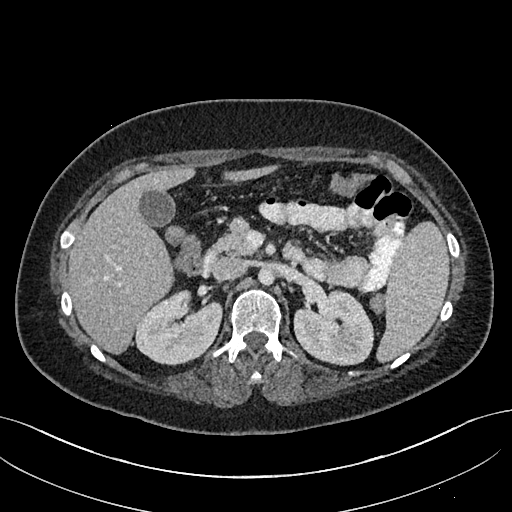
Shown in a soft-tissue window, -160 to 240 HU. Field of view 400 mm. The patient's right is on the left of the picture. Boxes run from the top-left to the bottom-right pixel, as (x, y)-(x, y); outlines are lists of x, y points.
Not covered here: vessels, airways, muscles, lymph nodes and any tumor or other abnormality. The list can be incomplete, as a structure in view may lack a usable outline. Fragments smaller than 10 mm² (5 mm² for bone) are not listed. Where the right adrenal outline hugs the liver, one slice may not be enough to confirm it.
Transverse CT slice, boy aged 16, with contrast.
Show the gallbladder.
At (136, 188)-(175, 227).
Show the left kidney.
Outline (335, 290) (349, 294) (359, 303) (373, 331) (373, 341) (368, 355) (363, 361) (354, 365) (337, 365) (311, 355) (298, 341) (294, 329) (294, 315) (300, 309) (312, 310) (340, 326) (342, 320) (328, 299) (328, 295).
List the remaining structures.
Vertebral canal: (247, 333)-(264, 348)
Liver: outline (175, 168) (191, 168) (194, 173) (169, 188) (144, 187) (134, 205) (140, 220) (157, 234) (165, 246) (173, 282) (169, 290) (141, 316) (127, 347) (115, 354) (102, 347) (78, 319) (69, 282) (72, 249) (90, 216) (113, 192) (143, 175); outline (268, 166) (277, 167) (269, 173) (251, 179) (229, 180) (223, 176) (224, 173) (228, 171) (243, 171)
Spleen: outline (425, 221) (437, 227) (447, 251) (448, 278) (443, 300) (426, 333) (405, 351) (381, 362) (376, 353) (386, 329) (388, 280) (406, 237)
Pancreas: (226, 217)-(257, 256)
Duodenum: outline (221, 237) (224, 238) (225, 249) (217, 256) (213, 267) (208, 276) (205, 278) (202, 276) (204, 271) (204, 254) (206, 250) (216, 243)
Small bowel: outline (379, 173) (386, 175) (397, 190) (413, 201) (413, 209) (405, 222) (403, 240) (383, 286) (365, 291) (317, 281) (297, 262) (283, 257) (283, 245) (294, 239) (306, 256) (325, 262) (338, 262) (347, 255) (365, 258) (372, 251) (373, 238) (365, 228) (320, 233) (304, 224) (273, 223) (259, 211) (262, 200) (276, 194) (282, 202) (303, 198) (315, 204) (345, 207)
Large bowel: (165, 224)-(203, 277); (329, 171)-(371, 197); (368, 292)-(384, 314)
Right kidney: outline (185, 289) (191, 293) (188, 303) (190, 313) (212, 302) (220, 305) (221, 319) (215, 337) (201, 355) (189, 361) (170, 364) (154, 360) (138, 348) (136, 343) (138, 323) (152, 308)
Bone: (61, 232)-(74, 247); (61, 292)-(71, 314); (91, 346)-(104, 360); outline (251, 290) (259, 290) (268, 294) (276, 302) (279, 309) (280, 318) (277, 340) (282, 349) (281, 358) (278, 361) (265, 346) (268, 337) (262, 331) (248, 331) (242, 338) (245, 347) (238, 351) (232, 361) (229, 359) (227, 349) (214, 355) (216, 351) (232, 338) (234, 328) (232, 311) (234, 303) (242, 294); (252, 373)-(260, 378); (391, 353)-(409, 367); (440, 302)-(452, 320); (448, 234)-(459, 256)
Body surface (skin): outline (229, 98) (302, 98) (360, 106) (402, 124) (443, 159) (471, 199) (487, 239) (493, 267) (493, 309) (489, 332) (479, 352) (464, 369) (442, 385) (374, 415) (282, 435) (230, 437) (182, 433) (94, 407) (61, 389) (32, 364) (22, 348) (16, 327) (16, 282) (32, 223) (54, 181) (87, 146) (111, 128) (135, 116) (177, 104)